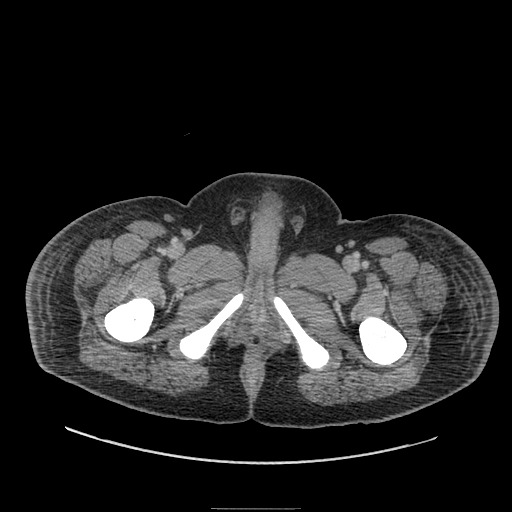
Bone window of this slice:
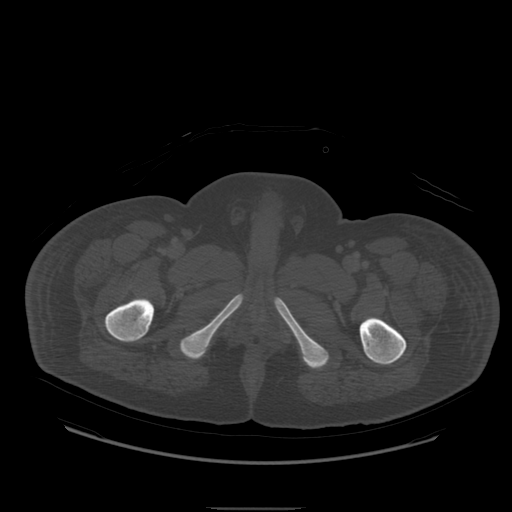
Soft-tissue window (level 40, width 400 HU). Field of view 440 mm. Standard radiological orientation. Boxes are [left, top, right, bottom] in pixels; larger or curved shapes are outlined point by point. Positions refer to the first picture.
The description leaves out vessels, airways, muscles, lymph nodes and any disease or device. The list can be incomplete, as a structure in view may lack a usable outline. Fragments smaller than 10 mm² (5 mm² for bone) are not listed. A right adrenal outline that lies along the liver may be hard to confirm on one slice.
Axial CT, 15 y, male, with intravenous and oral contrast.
Outlined structures:
The right proximal femur is at [105, 298, 154, 341]. Rectum at [244, 331, 265, 355]. Left proximal femur at [359, 317, 406, 364]. The other bones are at outline 238,294 241,294 243,297 241,303 217,328 211,337 204,353 198,358 194,359 185,355 180,349 180,341 186,336 208,324 224,308 227,303; outline 276,297 280,298 284,302 301,328 327,352 328,359 324,365 319,368 312,368 303,360 302,353 295,336 276,309 274,303 274,299. The outer skin contour is at outline 243,172 285,174 308,180 323,189 351,220 386,214 418,216 443,226 468,244 487,268 499,305 495,338 476,379 452,395 401,417 378,423 305,429 299,426 273,427 249,420 212,423 154,415 95,395 55,377 39,365 28,329 26,281 36,257 55,234 78,217 107,204 143,196 161,196 184,202 216,180.